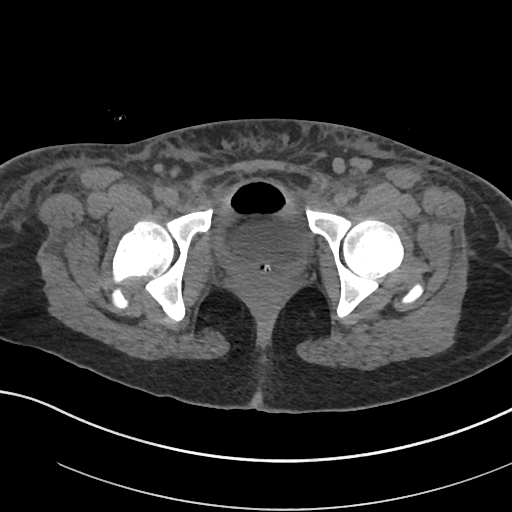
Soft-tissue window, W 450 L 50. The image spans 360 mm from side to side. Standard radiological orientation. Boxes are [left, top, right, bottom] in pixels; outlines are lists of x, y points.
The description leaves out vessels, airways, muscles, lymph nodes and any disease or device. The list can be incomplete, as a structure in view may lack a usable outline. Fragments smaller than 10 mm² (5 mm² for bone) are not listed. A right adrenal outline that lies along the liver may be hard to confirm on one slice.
Axial CT image, female, 15 years old.
Structures:
[{"structure": "bladder", "location": ["outline 251,178 267,178 288,188 301,205 309,231 310,252 305,266 295,275 237,275 228,270 216,255 214,238 218,208 233,186"]},
{"structure": "rectum", "location": ["[249, 294, 280, 321]"]},
{"structure": "uterus with cervix", "location": ["[236, 277, 292, 295]"]},
{"structure": "head of the right femur", "location": ["outline 138,220 150,220 161,224 173,241 174,254 170,266 160,276 156,278 129,277 121,284 120,290 129,301 129,306 121,310 114,307 111,302 113,291 111,263 121,236 130,231"]},
{"structure": "head of the left femur", "location": ["outline 366,219 382,220 390,224 398,233 404,248 404,258 401,264 390,274 380,279 369,279 354,273 346,265 343,257 342,243 345,236 355,224", "outline 416,282 420,282 423,285 424,291 415,302 408,306 404,306 401,303 401,299"]},
{"structure": "remaining bones", "location": ["outline 209,209 212,213 208,229 206,231 197,231 189,242 181,278 184,315 180,320 175,320 164,311 162,306 146,289 146,285 151,280 163,275 169,269 174,259 175,245 167,229 167,224 187,214", "outline 308,209 340,216 350,222 351,227 341,243 343,261 354,274 365,279 375,280 378,285 348,314 342,317 337,314 341,284 334,255 326,238 320,233 315,233 311,230 306,214"]},
{"structure": "body surface (skin)", "location": ["outline 245,118 313,120 372,132 464,168 510,196 511,356 448,387 396,403 357,411 270,413 255,409 216,409 159,397 111,381 40,349 0,339 2,162 46,146 82,142 129,144 189,126"]}]